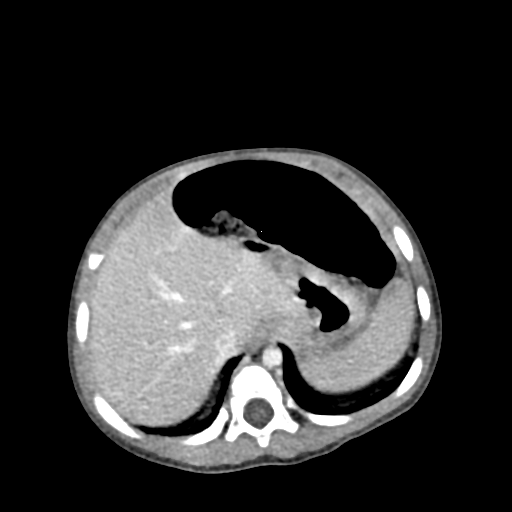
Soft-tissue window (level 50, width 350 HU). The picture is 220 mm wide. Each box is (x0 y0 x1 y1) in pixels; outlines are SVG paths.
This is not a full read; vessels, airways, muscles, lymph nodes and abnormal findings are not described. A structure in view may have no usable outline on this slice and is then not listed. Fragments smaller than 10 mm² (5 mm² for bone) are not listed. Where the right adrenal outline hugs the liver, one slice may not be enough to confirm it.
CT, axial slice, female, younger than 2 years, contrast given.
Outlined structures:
| Organ or tissue | Where |
|---|---|
| Spinal canal | (244 398 272 427) |
| Left lung | outline M287 357L293 367L296 381L309 396L311 401L320 408L318 410H314L309 407L301 405L290 392L284 378L285 359Z |
| Esophagus | (255 316 280 341) |
| Liver | outline M165 189L167 207L183 227L270 266L293 298L296 311L287 315H263L254 322L248 346L222 365L204 403L195 413L171 425L149 426L126 419L101 391L90 365L87 332L94 286L106 255L135 213Z |
| Spleen | outline M396 279L407 285L411 297V332L401 357L387 370L357 387L327 391L312 384L305 376L306 364L336 352L360 335L372 320L384 290Z |
| Stomach | outline M283 258L334 280L362 297L370 310L369 319L362 330L330 353L310 361L303 360L297 346L281 334L283 317L295 316L299 312L297 299L282 278L280 261Z |
| Small intestine | outline M241 240H254L277 250L281 253L277 264L272 265L255 255L232 247L233 244Z |
| Large intestine | outline M237 158L282 160L325 174L372 216L397 253L406 278L390 280L372 307L364 295L349 285L267 243L243 238L225 244L190 229L170 208L171 187L183 174Z |
| Bones | (76 302 88 341); (88 254 103 269); outline M97 396L102 398L138 437L128 435L109 423L98 411L95 403V398Z; outline M222 408L227 412V418L223 423L221 430L214 438L201 444L195 445L187 444L184 442L192 436L207 429L217 418Z; outline M247 366H259L269 374L280 391L281 403L284 409L290 419L297 425L293 432L281 428L272 430L265 446H261L254 435L245 431L239 433L232 441L226 439L233 418L230 404L234 395L232 384L236 376Z with a hole M255 396L264 397L274 409L273 418L261 430L248 424L242 417L243 405L249 398Z; (308 414 349 425); (394 227 412 260); (396 358 421 395); (417 287 429 319) |
| Skin surface | outline M260 148L309 150L341 160L372 180L401 211L423 248L439 298L441 343L435 367L423 392L402 413L312 459L225 473H198L149 461L107 437L88 416L74 388L66 349V322L80 257L106 211L146 176L200 156Z |